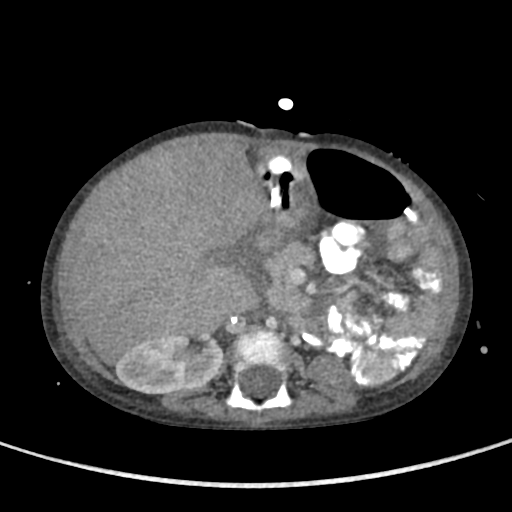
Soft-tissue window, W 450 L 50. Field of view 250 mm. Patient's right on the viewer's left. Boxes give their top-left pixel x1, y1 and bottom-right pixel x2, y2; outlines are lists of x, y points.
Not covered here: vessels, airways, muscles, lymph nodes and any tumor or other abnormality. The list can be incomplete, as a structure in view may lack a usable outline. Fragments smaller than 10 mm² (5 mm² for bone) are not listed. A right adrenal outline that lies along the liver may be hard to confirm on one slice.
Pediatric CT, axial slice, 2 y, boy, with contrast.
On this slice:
Spinal canal: x1=240 y1=367 x2=279 y2=396
Liver: outline [216, 141, 239, 141, 247, 145, 244, 153, 263, 189, 265, 202, 255, 228, 235, 243, 210, 252, 207, 257, 220, 267, 239, 264, 259, 298, 259, 305, 229, 314, 210, 333, 203, 332, 194, 337, 162, 334, 137, 341, 110, 366, 91, 346, 71, 295, 71, 260, 82, 223, 109, 187, 132, 168, 176, 148]
Spleen: x1=366 y1=357 x2=390 y2=379
Stomach: x1=256 y1=163 x2=305 y2=231
Pancreas: x1=263 y1=240 x2=316 y2=313
Duodenum: x1=255 y1=228 x2=282 y2=253; x1=286 y1=315 x2=325 y2=346
Small intestine: x1=319 y1=222 x2=370 y2=274; outline [408, 208, 424, 216, 438, 245, 442, 266, 439, 306, 429, 336, 413, 362, 386, 383, 362, 387, 352, 376, 347, 355, 339, 357, 324, 351, 328, 341, 328, 309, 337, 297, 356, 288, 357, 308, 362, 314, 367, 315, 378, 307, 387, 317, 392, 310, 379, 300, 383, 292, 389, 289, 417, 291, 408, 269, 412, 262, 398, 264, 387, 256, 388, 227] with a hole [379, 356, 391, 358, 391, 371, 385, 378, 373, 380, 365, 375, 365, 370]
Large intestine: outline [317, 147, 355, 152, 390, 170, 406, 186, 413, 205, 406, 207, 400, 217, 386, 228, 383, 242, 375, 239, 367, 226, 327, 215, 316, 206, 304, 159, 311, 149]; x1=306 y1=354 x2=352 y2=389
Right kidney: outline [168, 336, 187, 338, 192, 353, 199, 352, 206, 346, 218, 346, 222, 352, 222, 360, 217, 372, 195, 389, 160, 394, 138, 391, 119, 379, 116, 364, 129, 349, 139, 343]
Skeleton: x1=229 y1=387 x2=256 y2=409; x1=241 y1=333 x2=276 y2=361; x1=264 y1=387 x2=289 y2=407
Outer skin contour: outline [204, 120, 235, 120, 281, 128, 291, 133, 337, 134, 355, 138, 400, 160, 443, 201, 459, 227, 469, 256, 473, 285, 471, 311, 455, 354, 422, 393, 394, 411, 353, 423, 257, 431, 200, 429, 157, 423, 121, 411, 87, 391, 66, 372, 48, 342, 40, 310, 44, 259, 60, 217, 86, 181, 115, 156, 153, 134]